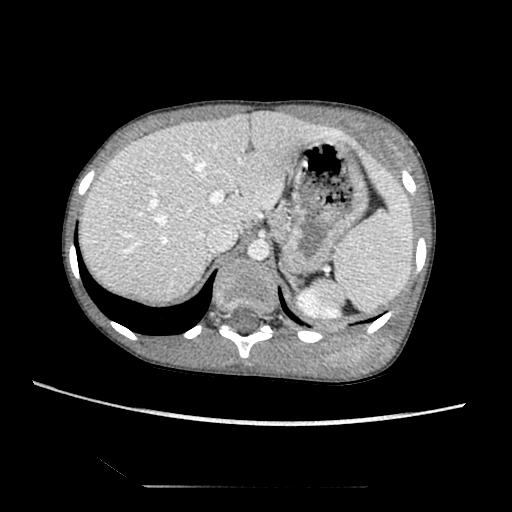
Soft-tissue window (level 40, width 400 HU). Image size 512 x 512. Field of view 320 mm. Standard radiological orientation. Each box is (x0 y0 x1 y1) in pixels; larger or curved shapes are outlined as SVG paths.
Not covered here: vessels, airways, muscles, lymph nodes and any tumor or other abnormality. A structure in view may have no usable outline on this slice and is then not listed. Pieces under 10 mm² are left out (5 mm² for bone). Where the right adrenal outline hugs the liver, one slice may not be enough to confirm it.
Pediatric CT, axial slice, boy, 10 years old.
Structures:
Spinal canal at (231 306 258 331). Right lung at outline M80 261L95 283L106 292L149 308L179 306L198 295L211 279L209 304L201 318L180 333L155 335L133 331L111 319L90 296L80 274Z. The liver is at outline M254 111L285 113L347 133L401 186L411 211L412 261L409 278L391 300L385 303L401 272L398 227L356 151L335 136L312 140L296 152L284 176L277 203L252 226L239 232L233 244L216 255L192 287L176 299H134L109 289L94 277L82 254L79 225L90 187L110 159L131 142L152 132L186 122Z. Spleen: outline M378 210H384L391 217L399 246V268L388 293L369 313L362 311L346 296L340 306L326 303L312 284L321 279L332 281L335 278L333 256L337 245L349 231Z. The stomach is at outline M330 139L342 143L356 158L367 187V209L337 240L319 268L309 273H296L282 261V248L295 216L293 179L296 163L309 145Z. Pancreas at (270 203 292 242). The left adrenal gland is at outline M279 259L282 265L289 272L305 279V283L300 286L297 291L290 284L278 267L277 263Z. Left kidney: outline M303 288H308L312 290L316 294L318 300L326 306L340 309L342 312L341 315L336 317H312L300 311L294 302V298L301 292Z. Skeleton at (69 246 78 277); (78 171 94 194); (111 322 136 339); (184 325 201 338); outline M224 325L242 337H247L258 332L261 330L260 328L266 325L271 330V336L265 340H260L254 343L249 349L248 355L246 357H242L236 344L219 332L221 327Z; (298 330 321 342); (368 312 391 333); (402 171 415 192); (415 238 426 270). Outer skin contour at outline M206 100H324L352 104L392 121L417 149L433 196V261L409 336L396 359L377 376L358 383L319 385L261 377H217L171 371L124 350L82 308L68 279L63 259L64 216L76 178L103 143L127 122L160 108Z.